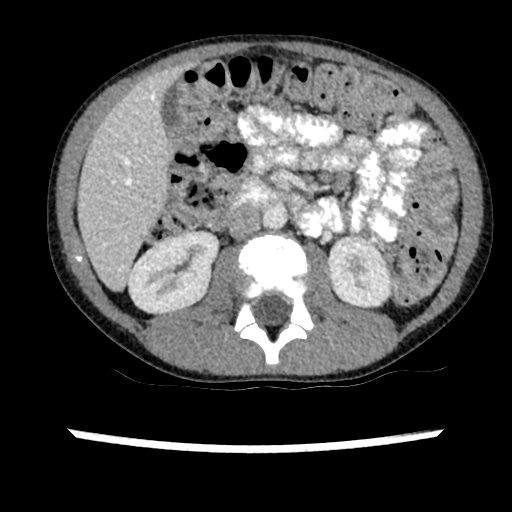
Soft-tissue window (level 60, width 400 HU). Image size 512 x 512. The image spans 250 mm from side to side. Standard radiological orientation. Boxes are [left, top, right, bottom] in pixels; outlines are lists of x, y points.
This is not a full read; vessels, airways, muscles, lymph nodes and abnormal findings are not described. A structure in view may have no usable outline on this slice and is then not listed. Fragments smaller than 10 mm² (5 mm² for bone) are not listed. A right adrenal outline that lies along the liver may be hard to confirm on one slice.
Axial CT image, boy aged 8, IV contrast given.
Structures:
Liver at outline 187,62 195,62 195,65 185,68 165,88 159,101 160,124 167,147 163,204 135,252 124,287 113,290 97,274 80,228 78,192 84,162 101,123 127,93 151,76. Right kidney at outline 194,231 208,232 218,241 217,254 211,265 209,284 204,296 192,305 165,313 150,313 139,308 129,292 129,278 134,264 162,240. The large intestine is at outline 236,54 332,62 364,69 397,85 413,106 414,113 411,116 388,113 383,117 383,125 378,132 363,135 346,129 335,114 310,103 292,101 290,109 284,111 265,102 231,101 228,108 237,113 235,125 240,138 248,146 250,157 247,171 229,201 227,225 219,230 211,223 205,224 150,243 146,239 163,210 169,182 170,158 164,128 172,130 183,123 179,99 182,91 177,81 183,72 193,70 203,62; outline 431,130 439,131 444,137 457,170 456,242 451,264 439,286 420,302 402,307 393,297 390,268 381,246 393,244 398,238 407,213 408,194 418,177 423,154 421,138. Gallbladder: [161, 84, 181, 127]. Duodenum at outline 251,175 260,177 269,187 274,190 292,192 301,195 306,201 305,207 301,212 292,214 289,212 288,206 283,200 276,201 264,210 259,210 250,202 244,201 235,211 232,212 229,209 229,206 236,191 242,182. The small intestine is at outline 257,104 286,114 295,111 310,115 329,114 343,130 363,137 378,135 385,125 385,118 392,113 407,118 417,116 432,124 419,138 421,155 417,174 407,192 405,214 399,222 395,240 377,244 360,233 337,234 328,228 317,239 295,226 292,218 300,215 309,202 320,196 331,195 340,205 345,205 354,192 356,175 344,171 331,173 282,167 272,167 263,175 251,174 252,151 240,132 237,118 244,109. Left kidney at outline 347,235 358,235 366,239 379,251 385,261 390,278 390,292 387,300 378,307 362,308 347,303 340,299 332,288 328,261 330,249 338,239. The bones are at outline 270,235 293,240 305,254 307,271 293,276 292,279 300,280 305,287 301,296 313,324 311,329 304,331 304,339 294,338 279,350 278,362 275,364 267,363 262,348 253,340 240,337 240,333 234,329 245,304 249,306 254,322 272,343 291,323 293,299 275,288 264,289 258,295 249,297 246,292 255,279 239,266 238,259 243,247 254,238. Skin surface at outline 233,34 316,36 344,42 385,58 419,76 440,92 463,119 479,148 489,181 493,213 491,248 481,278 466,303 448,323 407,355 379,371 329,384 280,381 204,383 173,377 138,359 106,336 80,311 58,279 48,245 48,184 58,143 74,113 100,85 142,58 183,42.